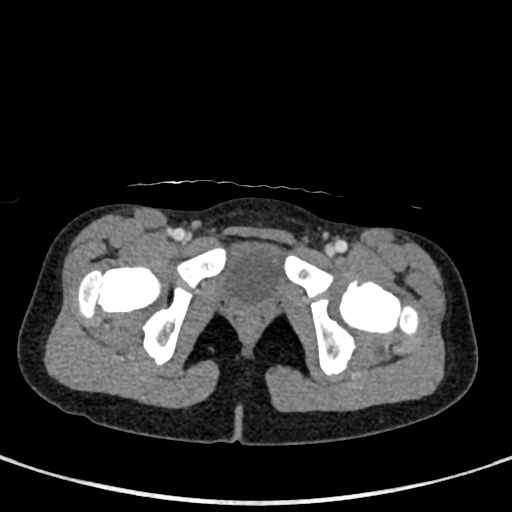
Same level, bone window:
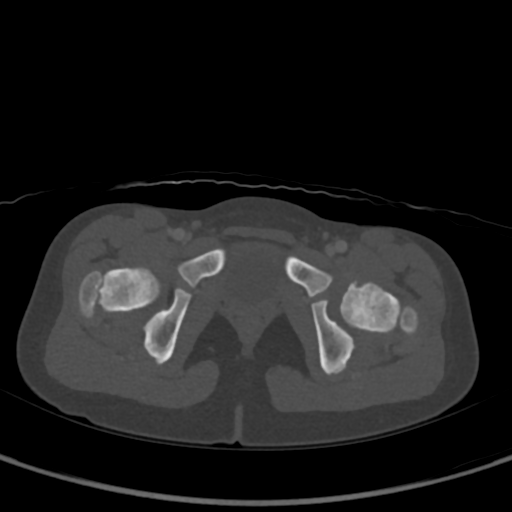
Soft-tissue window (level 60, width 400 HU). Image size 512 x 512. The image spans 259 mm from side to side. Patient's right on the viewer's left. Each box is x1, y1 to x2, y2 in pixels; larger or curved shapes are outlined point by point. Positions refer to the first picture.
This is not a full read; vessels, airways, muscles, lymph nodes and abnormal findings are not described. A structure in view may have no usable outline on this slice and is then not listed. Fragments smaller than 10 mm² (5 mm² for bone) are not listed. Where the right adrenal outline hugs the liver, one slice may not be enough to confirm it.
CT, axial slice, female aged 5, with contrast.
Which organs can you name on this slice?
Urinary bladder, rectum, right proximal femur and left proximal femur.
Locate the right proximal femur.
Outline [127, 266, 144, 267, 154, 275, 160, 284, 160, 293, 157, 298, 140, 309, 120, 312, 104, 311, 98, 303, 94, 307, 92, 316, 85, 317, 78, 305, 78, 289, 83, 277, 91, 271, 104, 274, 112, 268].
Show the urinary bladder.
Outline [244, 242, 271, 244, 282, 251, 281, 289, 278, 298, 268, 306, 247, 307, 228, 303, 222, 298, 220, 281, 227, 264, 230, 247].
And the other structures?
- Rectum: x1=235 y1=316 x2=261 y2=342
- Left proximal femur: outline [352, 280, 356, 280, 358, 285, 371, 281, 395, 296, 402, 309, 406, 305, 414, 308, 418, 316, 415, 331, 408, 334, 396, 326, 387, 333, 376, 333, 348, 325, 340, 315, 339, 303, 346, 287]
- Other bones: outline [178, 289, 185, 290, 189, 294, 189, 302, 179, 327, 173, 352, 166, 361, 159, 363, 148, 353, 144, 346, 144, 327, 153, 315, 171, 305, 174, 299, 174, 294]; x1=178 y1=249 x2=225 y2=285; outline [291, 256, 296, 257, 328, 274, 331, 278, 331, 281, 328, 286, 317, 295, 311, 296, 301, 285, 291, 280, 287, 275, 285, 268, 286, 260]; x1=312 y1=300 x2=353 y2=373
- Skin surface: outline [241, 196, 285, 200, 339, 222, 406, 230, 439, 246, 459, 272, 475, 331, 477, 368, 466, 393, 438, 415, 382, 435, 332, 445, 256, 449, 226, 443, 191, 445, 128, 435, 66, 413, 46, 402, 29, 386, 18, 362, 18, 335, 48, 249, 70, 221, 88, 210, 109, 204, 138, 203, 194, 210]